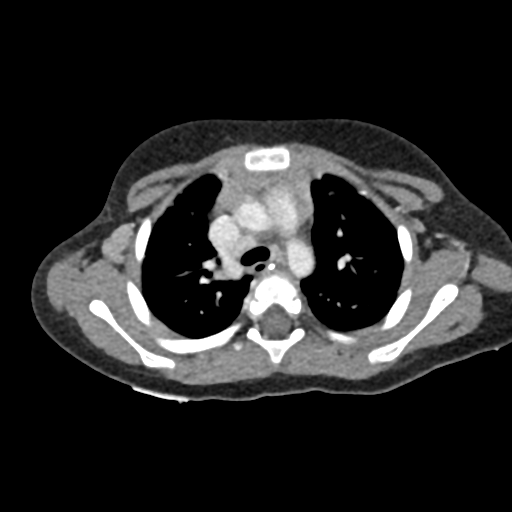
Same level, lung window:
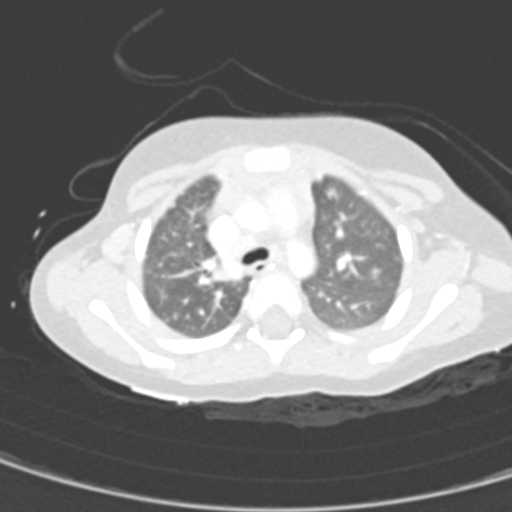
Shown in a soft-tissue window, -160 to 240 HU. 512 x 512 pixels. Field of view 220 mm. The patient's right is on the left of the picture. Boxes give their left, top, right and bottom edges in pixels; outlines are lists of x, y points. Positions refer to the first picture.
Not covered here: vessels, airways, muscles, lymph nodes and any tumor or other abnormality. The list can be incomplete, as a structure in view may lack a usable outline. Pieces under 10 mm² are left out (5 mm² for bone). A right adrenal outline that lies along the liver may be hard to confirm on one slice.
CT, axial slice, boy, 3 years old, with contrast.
On this slice:
- Spinal canal: outline (273, 305) (281, 306) (285, 309) (290, 317) (289, 328) (285, 333) (280, 336) (274, 336) (269, 334) (260, 325) (260, 319) (263, 313)
- Right lung: outline (205, 176) (213, 177) (218, 184) (211, 205) (204, 214) (207, 225) (205, 237) (215, 253) (199, 263) (198, 268) (205, 272) (197, 283) (211, 286) (219, 282) (239, 282) (244, 277) (249, 280) (234, 318) (218, 331) (192, 337) (173, 329) (154, 313) (144, 295) (143, 274) (148, 244) (156, 224) (187, 188); 17.2 cm²
- Left lung: outline (325, 172) (341, 174) (352, 180) (385, 213) (395, 227) (404, 261) (402, 282) (387, 313) (374, 325) (354, 332) (336, 331) (319, 322) (300, 289) (301, 279) (313, 265) (308, 238) (312, 215) (311, 185); 22.6 cm²
- Thymus: outline (288, 168) (307, 170) (311, 176) (308, 187) (313, 208) (303, 221) (300, 222) (298, 219) (294, 190) (291, 184) (284, 179) (249, 192) (231, 211) (218, 214) (214, 212) (224, 183) (232, 175) (240, 172) (279, 171); 4.5 cm²
- Esophagus: left=253, top=256, right=284, bottom=274
- Bones: outline (94, 300) (100, 300) (105, 304) (115, 322) (138, 345) (152, 354) (170, 359) (174, 363) (173, 367) (146, 365) (143, 362) (137, 350) (118, 331) (106, 320) (96, 315) (90, 310) (89, 305); left=127, top=282, right=149, bottom=324; left=135, top=220, right=150, bottom=259; outline (233, 326) (237, 326) (237, 328) (225, 342) (220, 345) (216, 345) (199, 351) (175, 352) (167, 349) (159, 342) (160, 339) (198, 340) (213, 336); outline (273, 148) (283, 148) (288, 152) (289, 162) (286, 167) (261, 170) (249, 169) (246, 167) (245, 158) (248, 153) (257, 150); outline (251, 328) (256, 329) (260, 337) (267, 341) (287, 340) (293, 331) (296, 329) (301, 329) (303, 331) (303, 335) (283, 353) (279, 361) (274, 362) (271, 358) (270, 353) (264, 347) (248, 337) (247, 334); outline (272, 276) (278, 276) (287, 280) (294, 288) (295, 295) (292, 298) (294, 300) (298, 299) (300, 301) (300, 309) (297, 313) (289, 312) (277, 302) (271, 303) (261, 313) (257, 315) (254, 315) (250, 311) (249, 303) (252, 300) (257, 300) (255, 297) (256, 288) (264, 279); left=329, top=331, right=353, bottom=343; outline (448, 284) (454, 285) (457, 288) (457, 294) (455, 297) (432, 320) (414, 335) (393, 359) (383, 361) (376, 360) (372, 362) (370, 361) (368, 356) (372, 351) (398, 341) (413, 330) (425, 317) (437, 292) (442, 287); left=384, top=290, right=411, bottom=328; left=398, top=226, right=412, bottom=260
- Skin surface: outline (326, 117) (372, 123) (407, 139) (427, 154) (472, 201) (510, 231) (510, 345) (446, 365) (404, 385) (375, 394) (310, 392) (250, 400) (176, 401) (143, 393) (96, 371) (68, 353) (44, 330) (32, 304) (32, 285) (40, 264) (57, 245) (94, 217) (119, 168) (142, 142) (168, 127) (193, 120)